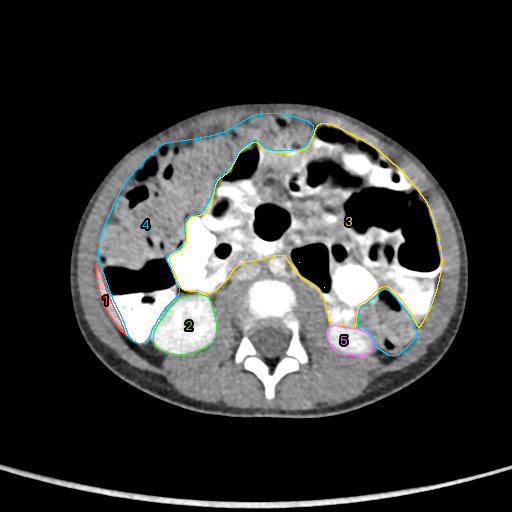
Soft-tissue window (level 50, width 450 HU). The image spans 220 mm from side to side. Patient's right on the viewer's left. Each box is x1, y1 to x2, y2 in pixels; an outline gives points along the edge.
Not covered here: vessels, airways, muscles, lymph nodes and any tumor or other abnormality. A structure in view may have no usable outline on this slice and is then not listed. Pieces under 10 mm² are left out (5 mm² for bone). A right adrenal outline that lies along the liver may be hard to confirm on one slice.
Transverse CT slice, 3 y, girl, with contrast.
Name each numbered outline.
1: liver
2: right kidney
3: small intestine
4: large intestine
5: left kidney
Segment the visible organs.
[{"structure": "liver", "location": ["outline [96, 264, 103, 278, 107, 293, 121, 321, 124, 332, 122, 332, 118, 328, 102, 302, 96, 277]"]},
{"structure": "large intestine", "location": ["outline [262, 113, 281, 113, 307, 120, 313, 125, 309, 141, 299, 149, 272, 150, 253, 140, 238, 151, 226, 171, 216, 179, 204, 209, 185, 220, 182, 245, 166, 257, 179, 287, 178, 295, 160, 315, 147, 342, 133, 341, 127, 334, 98, 261, 100, 235, 121, 187, 161, 144, 217, 134]", "outline [382, 289, 389, 290, 397, 298, 411, 317, 416, 330, 414, 340, 399, 354, 393, 356, 377, 348, 369, 332, 358, 326, 360, 306]"]},
{"structure": "right kidney", "location": ["outline [196, 294, 208, 296, 211, 302, 216, 320, 216, 333, 213, 341, 198, 351, 179, 355, 168, 353, 156, 347, 153, 342, 153, 332, 164, 313, 180, 297]"]},
{"structure": "small intestine", "location": ["outline [320, 123, 337, 126, 375, 147, 407, 176, 429, 206, 439, 239, 442, 264, 433, 301, 419, 327, 399, 297, 386, 286, 358, 305, 355, 326, 331, 323, 320, 292, 301, 278, 283, 255, 238, 265, 210, 293, 184, 290, 176, 279, 168, 257, 184, 245, 187, 220, 206, 209, 217, 180, 228, 171, 238, 153, 252, 142, 274, 152, 301, 150, 309, 144]"]},
{"structure": "left kidney", "location": ["x1=326 y1=325 x2=372 y2=355"]},
{"structure": "bones", "location": ["outline [264, 281, 282, 283, 292, 291, 294, 301, 290, 314, 296, 321, 297, 338, 305, 353, 305, 360, 293, 371, 286, 373, 279, 379, 270, 396, 266, 393, 262, 381, 237, 358, 238, 349, 241, 343, 246, 340, 253, 347, 257, 358, 270, 372, 273, 372, 288, 353, 293, 332, 284, 320, 280, 317, 258, 317, 250, 309, 249, 291, 254, 284]"]},
{"structure": "skin surface", "location": ["outline [244, 102, 311, 104, 354, 118, 406, 148, 433, 175, 449, 199, 461, 228, 467, 256, 465, 307, 457, 332, 441, 358, 402, 389, 357, 409, 325, 417, 296, 419, 214, 415, 179, 407, 131, 385, 111, 371, 84, 338, 72, 303, 70, 258, 78, 224, 98, 185, 121, 158, 179, 120, 218, 106]"]}]